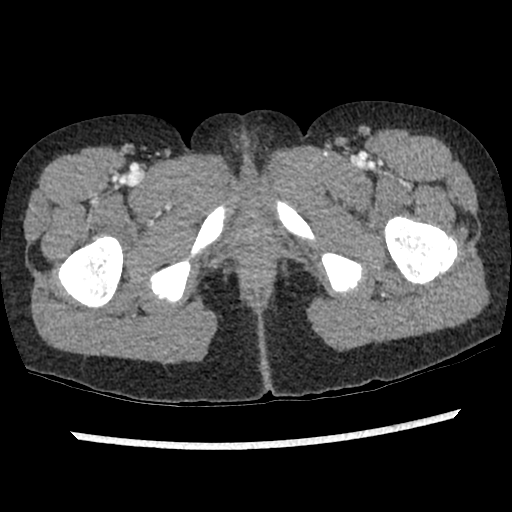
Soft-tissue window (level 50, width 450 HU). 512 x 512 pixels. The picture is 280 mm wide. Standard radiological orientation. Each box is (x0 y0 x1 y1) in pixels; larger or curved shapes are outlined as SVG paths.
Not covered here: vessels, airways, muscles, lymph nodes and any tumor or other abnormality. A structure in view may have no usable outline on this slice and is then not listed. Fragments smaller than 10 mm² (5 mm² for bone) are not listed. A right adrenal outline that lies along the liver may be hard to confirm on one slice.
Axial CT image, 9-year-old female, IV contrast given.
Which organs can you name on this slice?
Right proximal femur and left proximal femur.
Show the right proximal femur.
Outline M104 236L113 237L118 241L122 252V269L118 285L111 299L102 306L91 307L81 303L68 293L59 279L58 272L73 252Z.
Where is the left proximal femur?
Outline M396 216L433 226L455 240L457 252L447 270L424 283H414L403 275L388 249L385 237L386 223Z.
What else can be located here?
- Other bones: outline M186 260L190 265V270L181 297L173 302L164 297L160 298L153 292L151 288L150 278L155 273L164 268Z; outline M220 206H222L224 209V218L222 222L223 225L219 235L210 243L192 255V246L202 224L206 218L216 208Z; outline M279 201L287 204L302 218L309 226L314 236L313 239L302 237L295 234L282 223L279 218L277 210V203Z; outline M325 253H333L340 255L358 263L361 266V277L353 288H350L346 291H336L331 286L321 259Z
- Outer skin contour: outline M357 101L398 102L433 110L466 128L488 153L510 219V293L499 327L488 340L400 381L373 383L294 399L270 397L226 405L137 402L99 393L64 379L40 375L26 365L1 299V213L20 160L39 140L70 124L117 114L153 116L183 132L217 114L254 110L276 111L305 124L332 108Z